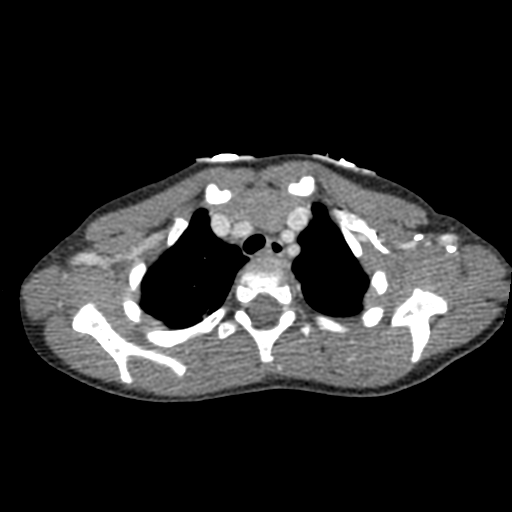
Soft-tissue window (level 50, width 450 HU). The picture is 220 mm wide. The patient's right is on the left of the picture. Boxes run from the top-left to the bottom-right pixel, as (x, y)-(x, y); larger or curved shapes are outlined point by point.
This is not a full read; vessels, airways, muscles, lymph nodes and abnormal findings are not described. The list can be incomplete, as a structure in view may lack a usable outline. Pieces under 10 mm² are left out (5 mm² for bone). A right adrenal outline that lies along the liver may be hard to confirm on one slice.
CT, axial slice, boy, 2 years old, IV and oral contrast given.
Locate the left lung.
Outline (314, 204) (324, 207) (367, 277) (361, 308) (351, 315) (329, 315) (315, 309) (306, 300) (302, 283) (292, 269) (302, 251) (298, 237) (314, 218); 9.7 cm².
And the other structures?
- Right lung: outline (199, 209) (207, 212) (211, 231) (224, 242) (237, 246) (247, 260) (236, 272) (219, 307) (204, 313) (192, 325) (170, 327) (141, 306) (142, 280) (149, 268) (178, 240); 13.5 cm²
- Spinal canal: (249, 295)-(280, 325)
- Esophagus: (254, 237)-(285, 257)
- Bones: outline (88, 303) (93, 304) (110, 327) (125, 341) (143, 350) (154, 351) (173, 358) (185, 367) (184, 372) (179, 375) (168, 365) (140, 355) (131, 354) (127, 356) (125, 362) (131, 381) (123, 381) (117, 363) (99, 342) (90, 334) (76, 331) (72, 326) (74, 317); (123, 299)-(140, 322); (129, 263)-(145, 290); outline (220, 309) (223, 309) (224, 313) (218, 322) (209, 331) (197, 333) (190, 336) (184, 341) (172, 346) (165, 347) (157, 345) (150, 341) (147, 336) (149, 332) (158, 329) (163, 331) (175, 331) (190, 328) (200, 323); (168, 218)-(187, 244); (206, 184)-(231, 204); (218, 323)-(234, 338); outline (240, 310) (243, 311) (249, 318) (250, 326) (257, 331) (273, 329) (278, 325) (281, 316) (287, 310) (290, 310) (294, 313) (294, 318) (291, 323) (279, 334) (272, 343) (270, 349) (270, 355) (272, 359) (270, 361) (262, 360) (260, 350) (255, 339) (236, 319) (236, 313); (237, 273)-(291, 304); (288, 176)-(313, 195); (303, 327)-(309, 334); (319, 318)-(343, 331); (341, 225)-(362, 256); (363, 307)-(383, 326); (372, 271)-(387, 294); outline (416, 288) (422, 291) (428, 291) (443, 299) (446, 303) (446, 310) (442, 313) (435, 313) (429, 317) (428, 325) (430, 332) (428, 340) (418, 359) (412, 361) (413, 342) (410, 328) (407, 325) (393, 326) (392, 318) (397, 308) (412, 295)
- Skin surface: outline (220, 154) (328, 156) (361, 166) (410, 190) (471, 229) (510, 262) (510, 304) (499, 325) (481, 345) (431, 377) (405, 389) (378, 396) (350, 397) (274, 389) (197, 401) (145, 401) (90, 386) (44, 360) (30, 343) (20, 312) (21, 289) (35, 265) (102, 205) (195, 161)